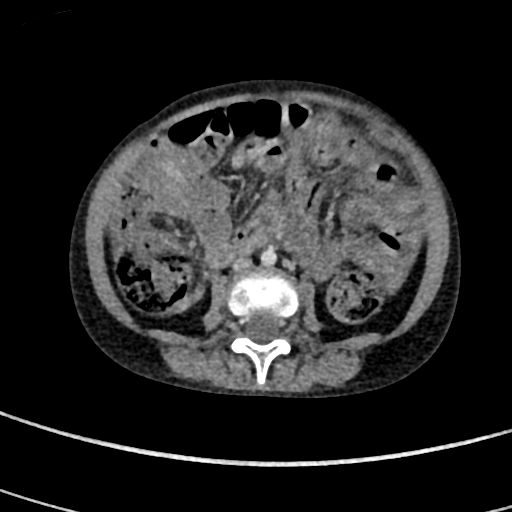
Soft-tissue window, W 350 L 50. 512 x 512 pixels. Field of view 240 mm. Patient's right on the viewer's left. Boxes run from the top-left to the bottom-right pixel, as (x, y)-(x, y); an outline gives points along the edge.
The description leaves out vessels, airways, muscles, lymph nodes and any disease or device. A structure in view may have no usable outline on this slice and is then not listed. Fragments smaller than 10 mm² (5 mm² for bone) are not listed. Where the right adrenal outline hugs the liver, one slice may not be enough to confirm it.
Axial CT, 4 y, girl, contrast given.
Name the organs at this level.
Large bowel and small bowel.
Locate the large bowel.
Outline (260, 97) (273, 98) (281, 105) (282, 132) (279, 137) (267, 140) (245, 137) (233, 141) (227, 145) (219, 162) (211, 167) (200, 154) (178, 153) (157, 159) (146, 168) (145, 181) (153, 199) (168, 212) (191, 220) (205, 247) (206, 273) (201, 295) (188, 307) (164, 317) (140, 313) (119, 291) (108, 247) (110, 210) (122, 177) (148, 141) (168, 124) (195, 111); outline (362, 268) (373, 268) (380, 272) (385, 287) (384, 300) (381, 307) (363, 321) (356, 324) (346, 323) (334, 317) (327, 310) (326, 291) (337, 274); (370, 128)-(395, 148).
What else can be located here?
Small bowel: outline (290, 99) (314, 102) (342, 113) (369, 140) (390, 153) (417, 184) (422, 209) (421, 241) (409, 273) (393, 295) (387, 292) (384, 274) (377, 267) (358, 267) (350, 259) (328, 280) (318, 282) (286, 249) (275, 243) (264, 245) (248, 256) (236, 257) (228, 266) (210, 268) (206, 244) (192, 218) (168, 209) (152, 193) (147, 177) (152, 165) (173, 156) (198, 156) (205, 161) (209, 172) (230, 189) (225, 210) (231, 225) (234, 227) (244, 222) (266, 195) (271, 177) (253, 165) (235, 169) (232, 166) (233, 151) (247, 139) (261, 142) (279, 140) (285, 132) (284, 103)
Bone: outline (259, 278) (277, 278) (285, 282) (295, 293) (297, 301) (295, 310) (289, 315) (282, 315) (271, 306) (261, 305) (258, 307) (250, 306) (247, 308) (246, 312) (239, 314) (234, 313) (231, 309) (229, 300) (237, 285) (246, 279); outline (238, 338) (247, 338) (258, 345) (266, 345) (274, 340) (282, 339) (288, 343) (290, 349) (287, 353) (279, 353) (270, 361) (265, 373) (264, 381) (263, 383) (259, 383) (257, 375) (258, 371) (256, 364) (252, 358) (245, 352) (234, 351) (231, 347) (232, 343)
Body surface (skin): outline (254, 79) (317, 81) (369, 99) (399, 120) (417, 138) (447, 183) (457, 216) (461, 255) (453, 317) (441, 343) (421, 366) (379, 390) (353, 397) (303, 399) (229, 395) (177, 387) (134, 373) (111, 359) (92, 340) (78, 316) (70, 286) (70, 236) (80, 198) (100, 163) (129, 131) (178, 98) (205, 88)